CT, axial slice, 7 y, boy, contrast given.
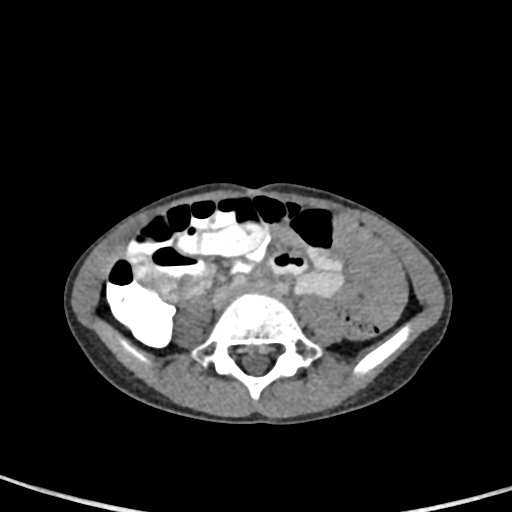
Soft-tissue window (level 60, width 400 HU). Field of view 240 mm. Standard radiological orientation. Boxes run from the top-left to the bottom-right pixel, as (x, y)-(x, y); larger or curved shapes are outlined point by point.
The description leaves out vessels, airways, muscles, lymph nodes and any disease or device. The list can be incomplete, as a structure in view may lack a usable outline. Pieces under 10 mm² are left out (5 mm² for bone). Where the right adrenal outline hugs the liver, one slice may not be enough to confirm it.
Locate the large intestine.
Outline (119, 258) (126, 259) (132, 265) (135, 278) (140, 285) (151, 289) (175, 307) (171, 320) (171, 336) (165, 347) (154, 347) (141, 342) (112, 312) (107, 297) (107, 279) (113, 264); outline (358, 290) (362, 290) (366, 293) (366, 298) (361, 309) (361, 313) (368, 318) (382, 324) (384, 327) (377, 335) (364, 339) (353, 339) (347, 337) (341, 329) (341, 313) (345, 307) (354, 304) (355, 295).
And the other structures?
Small intestine: outline (252, 194) (284, 198) (304, 207) (324, 207) (351, 215) (368, 227) (396, 254) (405, 274) (408, 298) (398, 319) (386, 329) (382, 322) (363, 313) (368, 297) (363, 288) (355, 291) (353, 303) (340, 308) (320, 296) (295, 294) (290, 282) (277, 275) (220, 274) (208, 289) (179, 303) (167, 300) (153, 288) (139, 282) (137, 271) (125, 250) (132, 236) (150, 218) (184, 202)
Skeleton: (121, 341)-(145, 361); outline (245, 294) (264, 295) (277, 300) (289, 311) (303, 336) (320, 350) (320, 354) (308, 365) (298, 367) (292, 375) (280, 375) (272, 380) (256, 399) (234, 375) (219, 373) (213, 361) (203, 365) (193, 355) (209, 339) (228, 307) with a hole (271, 342) (282, 343) (286, 351) (275, 366) (261, 377) (243, 373) (226, 350) (229, 345) (237, 343); outline (405, 327) (408, 328) (406, 338) (382, 361) (363, 373) (356, 372) (354, 370) (361, 360) (369, 353) (386, 342)
Outer skin contour: outline (212, 184) (232, 185) (251, 191) (283, 184) (314, 188) (377, 212) (421, 243) (447, 276) (451, 310) (440, 341) (415, 374) (399, 389) (370, 405) (332, 417) (292, 424) (233, 424) (186, 417) (143, 403) (103, 377) (78, 345) (66, 318) (64, 292) (72, 268) (91, 244) (121, 220) (166, 198)